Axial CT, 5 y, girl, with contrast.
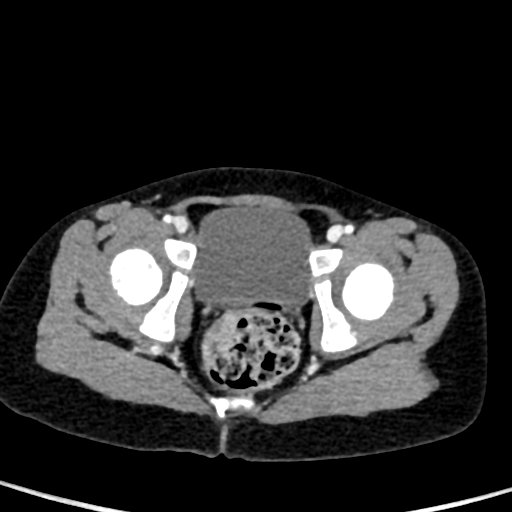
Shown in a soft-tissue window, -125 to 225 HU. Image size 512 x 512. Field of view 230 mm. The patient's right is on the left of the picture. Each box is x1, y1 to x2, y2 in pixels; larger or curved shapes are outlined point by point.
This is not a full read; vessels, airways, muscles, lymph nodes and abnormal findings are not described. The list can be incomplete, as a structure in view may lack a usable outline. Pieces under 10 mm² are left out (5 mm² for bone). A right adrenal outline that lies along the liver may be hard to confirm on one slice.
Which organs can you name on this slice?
Right femoral head, urinary bladder, rectum and left femoral head.
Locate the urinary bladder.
Outline [228, 208, 279, 210, 302, 219, 308, 236, 309, 281, 308, 292, 303, 298, 212, 301, 198, 294, 195, 276, 200, 224, 209, 213].
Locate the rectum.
Outline [248, 307, 272, 310, 290, 323, 300, 337, 299, 362, 280, 383, 267, 389, 253, 394, 222, 392, 210, 383, 202, 367, 202, 339, 208, 327, 222, 313].
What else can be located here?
- Right femoral head: x1=111 y1=250 x2=160 y2=304
- Left femoral head: x1=342 y1=263 x2=394 y2=320
- Other bones: outline [175, 272, 179, 272, 186, 276, 188, 280, 175, 309, 173, 336, 170, 340, 163, 341, 150, 337, 143, 333, 139, 328, 143, 323, 145, 316, 169, 291, 172, 276]; x1=165 y1=239 x2=195 y2=269; x1=211 y1=398 x2=251 y2=416; x1=309 y1=249 x2=342 y2=276; outline [326, 280, 329, 281, 331, 286, 330, 296, 332, 304, 343, 315, 344, 319, 349, 325, 349, 332, 353, 334, 356, 340, 352, 346, 337, 351, 326, 351, 321, 344, 323, 318, 314, 287, 316, 284]
- Skin surface: outline [216, 167, 275, 168, 326, 178, 428, 220, 450, 232, 465, 246, 483, 283, 490, 346, 487, 393, 478, 415, 467, 427, 439, 441, 388, 453, 266, 463, 115, 447, 58, 431, 1, 407, 1, 287, 34, 242, 56, 221, 83, 206, 156, 180]